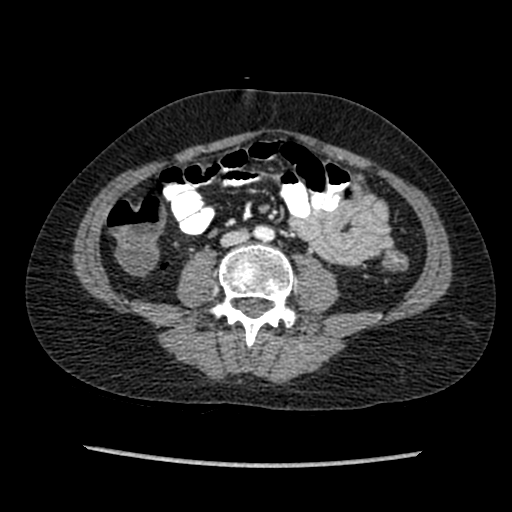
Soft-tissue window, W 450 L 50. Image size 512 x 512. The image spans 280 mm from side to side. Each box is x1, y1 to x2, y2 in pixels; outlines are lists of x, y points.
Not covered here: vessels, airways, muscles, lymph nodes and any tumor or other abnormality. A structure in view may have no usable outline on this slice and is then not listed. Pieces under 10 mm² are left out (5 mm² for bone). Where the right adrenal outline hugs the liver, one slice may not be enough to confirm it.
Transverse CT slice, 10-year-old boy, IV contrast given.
Outlined structures:
[{"structure": "large intestine", "location": ["outline [147, 192, 156, 194, 162, 200, 166, 213, 165, 223, 157, 238, 160, 251, 157, 265, 147, 275, 135, 276, 125, 271, 116, 258, 114, 251, 117, 242, 107, 229, 106, 215, 117, 200, 128, 199, 135, 204]", "x1=382 y1=245 x2=408 y2=273"]},
{"structure": "small intestine", "location": ["outline [274, 139, 303, 144, 321, 158, 358, 173, 386, 201, 391, 242, 378, 256, 354, 267, 324, 261, 290, 228, 288, 209, 279, 192, 279, 181, 273, 176, 261, 175, 255, 181, 240, 186, 220, 185, 214, 180, 199, 186, 198, 193, 213, 207, 215, 214, 203, 232, 189, 234, 182, 231, 162, 193, 159, 171, 171, 165, 183, 167, 214, 163, 230, 150, 245, 148, 253, 141]", "x1=243 y1=201 x2=252 y2=219"]},
{"structure": "skeleton", "location": ["outline [257, 245, 277, 250, 287, 260, 296, 282, 291, 283, 292, 288, 283, 300, 283, 307, 293, 312, 294, 318, 288, 327, 282, 318, 276, 326, 265, 322, 259, 327, 253, 343, 249, 346, 244, 325, 239, 320, 230, 324, 226, 315, 218, 316, 213, 309, 222, 305, 227, 297, 219, 278, 223, 259, 241, 247] with a hole [246, 295, 265, 297, 276, 304, 258, 318, 249, 318, 228, 302, 231, 297]"]},
{"structure": "outer skin contour", "location": ["outline [238, 88, 314, 92, 361, 104, 411, 138, 451, 182, 481, 233, 495, 283, 495, 315, 489, 340, 476, 363, 457, 382, 425, 397, 351, 410, 280, 411, 239, 405, 167, 403, 124, 397, 92, 387, 63, 370, 43, 349, 26, 309, 26, 271, 38, 233, 58, 197, 102, 150, 150, 113, 193, 94]"]}]